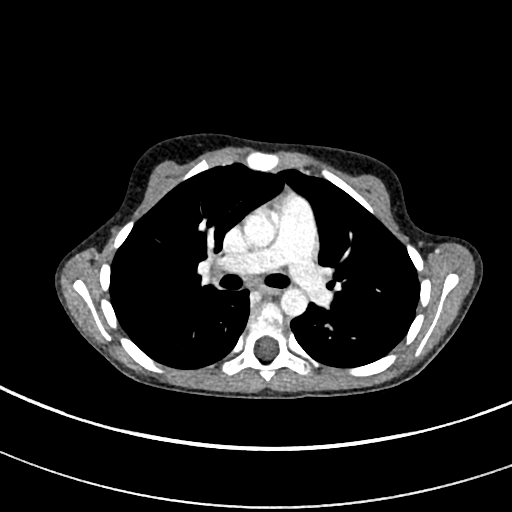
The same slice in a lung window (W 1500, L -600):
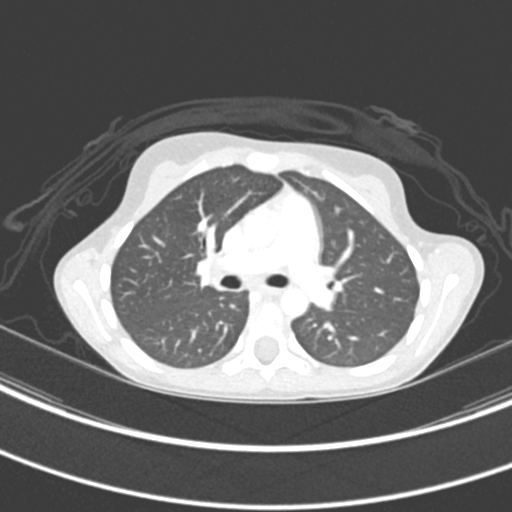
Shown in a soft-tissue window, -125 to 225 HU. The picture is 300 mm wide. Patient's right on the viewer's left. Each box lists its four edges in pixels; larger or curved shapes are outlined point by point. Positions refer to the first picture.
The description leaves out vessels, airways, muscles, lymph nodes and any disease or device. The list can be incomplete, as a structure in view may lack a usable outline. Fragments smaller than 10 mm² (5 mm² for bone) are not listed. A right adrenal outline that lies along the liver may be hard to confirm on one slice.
Axial CT image, 9 y, girl, contrast given.
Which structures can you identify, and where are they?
[{"structure": "right lung", "location": ["outline (232, 164) (269, 174) (271, 196) (226, 231) (219, 249) (215, 245) (214, 226) (209, 226) (205, 217) (200, 221) (197, 230) (205, 235) (205, 257) (197, 263) (196, 273) (203, 287) (212, 286) (217, 290) (224, 289) (220, 281) (225, 276) (236, 276) (241, 281) (239, 289) (248, 292) (247, 320) (235, 344) (220, 359) (201, 367) (172, 367) (143, 351) (121, 325) (110, 295) (112, 262) (134, 225) (170, 191) (197, 174)"]},
{"structure": "vertebral canal", "location": ["outline (264, 336) (269, 336) (275, 339) (278, 343) (278, 352) (275, 357) (270, 360) (262, 360) (258, 358) (254, 353) (254, 344) (256, 340)"]},
{"structure": "esophagus", "location": ["left=258, top=285, right=281, bottom=297"]},
{"structure": "left lung", "location": ["outline (284, 170) (321, 178) (342, 190) (402, 244) (415, 268) (419, 297) (413, 319) (404, 336) (387, 353) (369, 363) (353, 367) (322, 363) (305, 351) (290, 326) (293, 319) (311, 303) (328, 310) (336, 293) (342, 289) (342, 283) (334, 278) (333, 267) (319, 261) (320, 233) (309, 201) (287, 184) (278, 191) (272, 175)"]},
{"structure": "bone", "location": ["outline (77, 280) (80, 280) (84, 284) (95, 312) (104, 330) (109, 336) (109, 339) (106, 339) (103, 336) (94, 319) (92, 311) (86, 301) (74, 288) (73, 285)", "left=100, top=264, right=109, bottom=289", "left=101, top=300, right=115, bottom=327", "left=114, top=223, right=132, bottom=247", "outline (124, 338) (132, 342) (160, 370) (153, 371) (139, 364) (124, 349) (121, 341)", "left=186, top=161, right=207, bottom=177", "outline (269, 304) (274, 306) (282, 317) (281, 334) (285, 339) (287, 350) (303, 361) (303, 368) (306, 372) (299, 373) (287, 366) (282, 366) (274, 369) (272, 371) (273, 375) (267, 380) (260, 373) (260, 369) (253, 367) (245, 367) (235, 373) (228, 374) (223, 369) (224, 364) (236, 358) (244, 350) (246, 340) (252, 330) (252, 324) (258, 321) (263, 309) with a hole (264, 334) (274, 337) (278, 341) (280, 350) (268, 366) (263, 366) (253, 354) (255, 340)", "left=234, top=338, right=243, bottom=351", "outline (255, 153) (275, 156) (277, 158) (277, 162) (273, 167) (266, 170) (251, 167) (248, 163) (248, 158)", "left=288, top=335, right=308, bottom=357", "outline (324, 171) (329, 172) (347, 184) (366, 201) (371, 210) (366, 208) (346, 191) (328, 179) (324, 175)", "outline (387, 356) (395, 357) (393, 361) (384, 370) (380, 372) (363, 376) (354, 375) (351, 372) (355, 368) (370, 364)", "left=407, top=315, right=423, bottom=342", "left=408, top=249, right=423, bottom=269", "outline (450, 274) (455, 274) (458, 278) (458, 281) (446, 294) (441, 304) (441, 309) (435, 324) (421, 351) (418, 354) (416, 354) (416, 351) (420, 343) (434, 321) (440, 304) (444, 282) (448, 275)", "left=420, top=280, right=430, bottom=305"]},
{"structure": "body surface (skin)", "location": ["outline (196, 133) (329, 146) (375, 158) (398, 179) (407, 210) (417, 225) (434, 234) (459, 238) (475, 249) (481, 260) (481, 281) (477, 292) (450, 339) (419, 373) (392, 389) (359, 397) (255, 401) (194, 397) (159, 391) (137, 383) (118, 370) (79, 332) (56, 291) (56, 272) (60, 263) (118, 208) (132, 171) (147, 150) (169, 138)"]}]